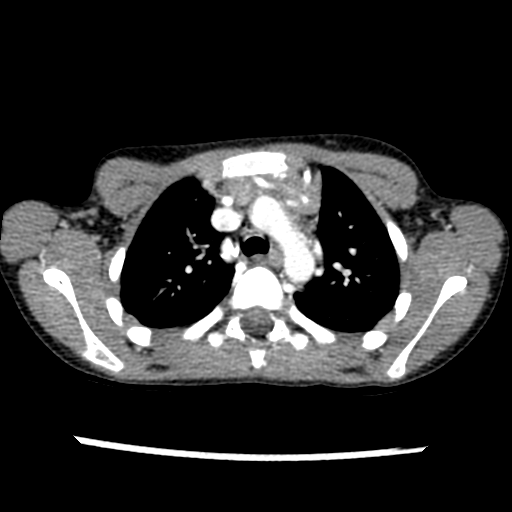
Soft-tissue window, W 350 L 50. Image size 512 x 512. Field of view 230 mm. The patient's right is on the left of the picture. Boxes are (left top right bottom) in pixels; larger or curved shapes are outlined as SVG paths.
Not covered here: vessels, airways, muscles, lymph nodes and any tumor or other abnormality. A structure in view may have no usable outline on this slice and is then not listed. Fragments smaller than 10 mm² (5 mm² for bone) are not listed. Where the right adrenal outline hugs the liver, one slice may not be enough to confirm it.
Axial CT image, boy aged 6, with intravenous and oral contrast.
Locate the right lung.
Outline M185 178L196 180L213 199L209 222L221 235L219 256L231 266L233 275L226 294L204 316L183 325L153 327L142 323L124 307L121 300L122 270L129 247L148 211L168 187Z; area 23.6 cm².
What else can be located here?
- Vertebral canal: outline M252 310H262L269 316L271 325L265 333L260 335H253L247 333L244 329L243 318L248 312Z
- Left lung: outline M324 167L338 170L360 190L383 224L398 264L399 283L393 305L364 331L348 332L326 327L305 315L294 298L296 292L302 291L324 272L323 250L317 233Z with a hole M337 261L351 270L347 281L333 267Z; area 21.4 cm²
- Thymus: (313 171 320 198)
- Esophagus: (263 251 283 266)
- Bone: outline M52 267L61 270L69 278L81 316L93 334L122 363L123 366L119 370L116 371L95 363L84 355L87 350V344L84 331L73 306L59 290L48 284L43 278V272Z; (106 298 122 325); (109 248 124 280); (127 326 150 345); outline M216 308H219L221 311V316L219 319L197 338L187 339L184 337L185 332L189 328L206 317Z; (208 334 222 346); outline M254 152H274L283 154L285 156L283 161L287 167L282 172L285 175L283 177L279 175L274 176L272 173H257L253 175L239 176L235 175L231 177L223 175V162L225 160L231 157Z; (226 317 244 340); outline M255 267H262L271 272L282 287L281 304L278 308L269 309L261 305H253L246 308L233 306L232 298L241 278L248 270Z; (250 350 265 367); outline M273 317L277 320L279 319L283 321L290 336L292 337L296 334L305 336L307 338L306 344L302 348L297 349L290 341H286L284 338L272 341L269 338V334L274 328L275 324V320L273 319Z; outline M292 306H294L306 318L331 333L334 339L330 342L318 341L311 333L291 317L289 311Z; (363 331 386 349); (387 222 407 259); outline M452 276L464 277L466 280L465 287L462 291H458L451 295L436 310L430 322L407 355L404 364V372L396 377L390 376L388 374V370L402 351L417 335L432 312L444 283L449 277Z; (395 292 411 321)
- Body surface (skin): outline M308 133L355 134L386 142L407 155L436 190L487 207L510 230V272L493 310L465 348L436 371L401 385L359 389L284 388L257 384L178 387L118 383L81 372L58 358L32 331L1 284V214L25 200L56 203L77 200L88 189L103 158L118 149Z